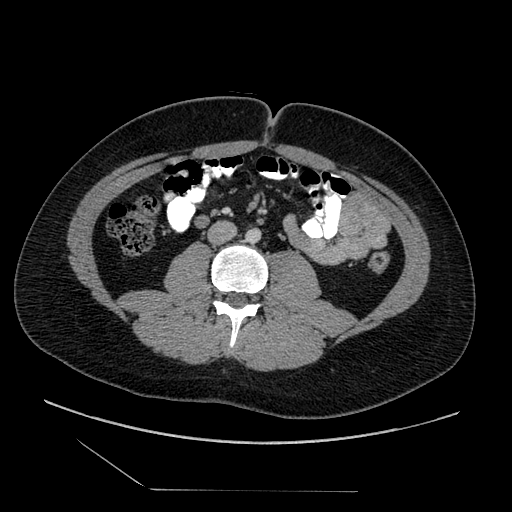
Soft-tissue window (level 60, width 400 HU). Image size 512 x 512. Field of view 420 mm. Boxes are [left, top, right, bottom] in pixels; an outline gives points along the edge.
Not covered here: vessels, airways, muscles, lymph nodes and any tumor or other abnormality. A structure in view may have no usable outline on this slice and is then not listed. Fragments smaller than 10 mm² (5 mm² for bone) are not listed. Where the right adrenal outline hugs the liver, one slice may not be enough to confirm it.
Transverse CT slice, boy, 15 years old, with intravenous and oral contrast.
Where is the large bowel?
Outline 146,194 154,195 160,204 154,227 156,240 147,252 141,255 128,256 122,252 118,242 105,230 106,209 109,203 114,200 120,199 130,205 139,196; outline 379,250 388,250 391,253 391,260 385,271 381,275 374,274 368,268 367,265 372,253.
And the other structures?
Small bowel: outline 234,153 243,156 243,165 235,171 231,178 214,179 207,190 205,199 197,205 197,211 186,232 181,234 175,231 166,214 167,204 161,194 160,172 181,160 216,158; outline 259,155 280,155 307,168 335,173 355,184 377,203 392,225 385,246 371,249 357,261 329,265 314,262 289,242 282,223 292,213 297,216 299,224 310,216 305,191 294,179 273,180 260,175 254,167 254,159
Bone: outline 231,246 250,248 263,258 267,267 267,278 265,285 258,291 253,293 235,290 221,291 213,284 212,264 214,259 222,250; outline 215,301 226,303 234,309 240,309 249,304 259,305 254,315 247,315 241,321 235,341 232,346 230,345 232,332 232,323 230,317 227,314 218,314 216,312 216,307 213,303
Body surface (skin): outline 234,95 252,96 274,110 300,102 324,106 358,118 401,144 433,179 463,237 475,288 471,335 460,358 442,376 396,401 364,413 325,421 298,421 224,403 170,401 135,395 74,371 41,350 27,336 16,313 14,277 30,227 58,181 105,136 146,112 193,98